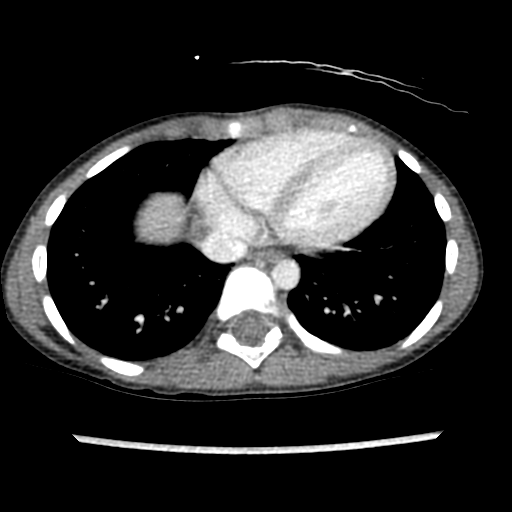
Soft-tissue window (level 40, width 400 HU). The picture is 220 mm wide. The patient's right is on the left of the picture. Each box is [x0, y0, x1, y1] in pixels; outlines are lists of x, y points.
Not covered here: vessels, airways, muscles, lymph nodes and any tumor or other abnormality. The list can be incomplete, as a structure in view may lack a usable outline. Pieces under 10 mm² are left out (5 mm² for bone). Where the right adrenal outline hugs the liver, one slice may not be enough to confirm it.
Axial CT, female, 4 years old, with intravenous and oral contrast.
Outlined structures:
Right lung: outline 182,140 216,142 220,146 186,187 162,187 144,192 131,207 127,232 135,246 147,250 169,250 185,245 198,252 221,270 219,296 199,329 180,346 137,358 106,353 83,340 69,327 54,300 48,279 48,247 52,229 71,197 113,163 145,145 with a hole 139,312 145,315 146,325 138,333 133,317
Liver: outline 157,193 178,195 185,209 187,220 185,231 179,239 169,243 146,241 140,236 137,229 137,219 141,208 151,196
Heart: outline 294,129 335,130 371,138 381,144 394,169 393,186 381,209 357,233 330,245 259,245 236,261 220,261 206,255 194,240 190,216 190,201 204,170 218,156 238,144
Spinal canal: outline 245,312 256,312 264,318 267,324 267,332 264,337 256,341 243,341 235,336 233,331 233,321 238,315
Esophagus: [252, 249, 277, 263]
Left lung: outline 398,161 420,179 443,225 445,247 439,291 420,321 403,336 377,347 348,347 307,329 290,307 288,299 290,293 304,282 317,275 323,276 348,257 362,251 360,240 390,205 398,180
Bones: [32, 246, 46, 281]; outline 46,296 52,300 73,341 72,343 67,340 56,329 47,316 43,305 43,300; [45, 195, 65, 225]; outline 124,147 126,147 127,150 123,154 97,173 91,176 87,176 89,170 101,159 116,150; [102, 358, 142, 375]; outline 242,267 255,268 265,274 269,279 269,285 273,293 273,301 270,300 268,305 275,308 275,313 248,308 226,319 220,318 218,315 218,308 226,282 232,272; outline 274,327 277,327 279,329 281,337 277,345 260,361 256,367 252,367 238,355 218,346 218,340 221,335 230,334 241,346 248,346 252,348 260,347 264,343 267,333; [229, 122, 240, 136]; outline 290,315 292,315 298,324 309,334 337,348 340,351 338,353 329,353 316,351 308,347 290,326 288,321; [399, 150, 420, 172]; outline 438,302 441,303 441,309 439,315 430,328 417,340 404,347 403,344 406,340; [435, 194, 450, 220]; [446, 240, 458, 273]
Skin surface: outline 285,103 331,106 367,116 409,142 453,185 469,212 479,239 482,278 471,309 447,337 399,369 350,385 307,394 214,398 161,394 116,385 50,360 20,335 1,303 1,253 32,203 59,172 106,138 154,118 183,112 234,112